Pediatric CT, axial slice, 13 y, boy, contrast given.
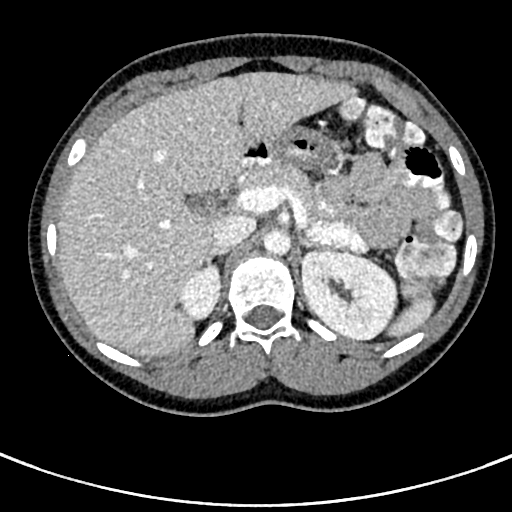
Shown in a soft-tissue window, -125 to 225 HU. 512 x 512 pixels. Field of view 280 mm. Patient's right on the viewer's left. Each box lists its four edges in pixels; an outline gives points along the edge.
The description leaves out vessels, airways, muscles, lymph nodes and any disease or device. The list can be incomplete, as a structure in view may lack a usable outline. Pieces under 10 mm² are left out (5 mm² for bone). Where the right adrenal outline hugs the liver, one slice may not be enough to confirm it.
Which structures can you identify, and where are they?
- Liver: outline (264, 72) (310, 76) (353, 86) (359, 91) (248, 143) (241, 150) (233, 169) (215, 190) (186, 196) (185, 206) (191, 214) (199, 218) (215, 216) (216, 219) (209, 247) (198, 268) (183, 281) (178, 293) (179, 309) (194, 327) (193, 337) (184, 347) (164, 357) (146, 358) (126, 353) (99, 339) (76, 309) (64, 284) (57, 255) (60, 206) (81, 160) (110, 125) (142, 104) (227, 76); area 117.8 cm²
- Right kidney: left=180, top=264, right=220, bottom=320; area 4.9 cm²
- Gallbladder: left=187, top=194, right=216, bottom=216; area 1.7 cm²
- Right adrenal: left=204, top=246, right=218, bottom=264
- Duodenum: outline (269, 137) (271, 138) (271, 161) (264, 163) (249, 172) (243, 180) (241, 191) (236, 196) (232, 198) (222, 197) (219, 191) (224, 182) (236, 169) (243, 152) (252, 144); area 3.9 cm²
- Pancreas: outline (273, 162) (287, 164) (301, 170) (306, 174) (309, 180) (313, 199) (313, 205) (309, 211) (306, 209) (298, 194) (287, 186) (244, 186) (244, 182) (249, 174); area 4.6 cm²
- Vertebral canal: left=248, top=305, right=278, bottom=329
- Stomach: outline (293, 125) (310, 128) (335, 141) (342, 148) (344, 154) (339, 168) (332, 173) (326, 174) (276, 159) (272, 154) (273, 138); area 7.6 cm²
- Left kidney: outline (314, 250) (338, 251) (362, 257) (393, 279) (397, 305) (392, 317) (377, 335) (364, 340) (352, 339) (325, 324) (310, 309) (302, 290) (301, 265) (304, 255); area 19.8 cm²
- Small bowel: outline (406, 145) (429, 147) (436, 154) (443, 172) (444, 183) (435, 191) (436, 209) (431, 222) (436, 240) (425, 240) (412, 230) (399, 240) (394, 249) (360, 255) (305, 236) (306, 224) (316, 204) (312, 183) (335, 174) (348, 173) (352, 167) (351, 156) (367, 150) (378, 150) (387, 166); area 32.9 cm²
- Large bowel: outline (355, 96) (381, 105) (399, 117) (415, 123) (423, 130) (426, 142) (423, 144) (406, 143) (390, 159) (384, 150) (372, 147) (366, 142) (359, 125) (347, 122) (338, 113) (338, 104); outline (443, 188) (451, 191) (450, 209) (458, 211) (463, 218) (461, 236) (454, 244) (457, 253) (456, 262) (441, 290) (427, 297) (407, 301) (400, 293) (394, 254) (402, 240) (413, 232) (426, 243) (440, 240) (434, 227) (434, 220) (438, 211) (437, 192); area 21.0 cm²
- Spleen: outline (433, 297) (436, 298) (436, 303) (429, 316) (419, 327) (400, 337) (385, 338) (383, 336) (383, 333) (391, 322) (406, 306) (414, 302); area 3.4 cm²
- Bone: left=47, top=224, right=56, bottom=254; left=68, top=140, right=85, bottom=165; outline (98, 343) (102, 343) (116, 349) (119, 352) (135, 360) (139, 364) (125, 364) (108, 357) (98, 348); left=199, top=322, right=221, bottom=345; outline (259, 257) (278, 261) (287, 269) (293, 287) (290, 325) (299, 336) (297, 339) (291, 333) (276, 337) (271, 342) (268, 353) (259, 342) (244, 340) (237, 334) (233, 338) (233, 345) (230, 345) (232, 333) (237, 326) (236, 315) (229, 299) (232, 276) (240, 264) with a hole (259, 303) (273, 305) (282, 309) (286, 315) (267, 330) (256, 329) (247, 324) (241, 316); left=309, top=320, right=335, bottom=340; outline (417, 333) (421, 333) (423, 335) (422, 338) (413, 347) (392, 356) (388, 357) (384, 355) (396, 344); left=449, top=147, right=464, bottom=174; left=463, top=235, right=476, bottom=274
- Body surface (skin): outline (241, 32) (321, 34) (353, 40) (384, 52) (408, 68) (437, 97) (473, 145) (487, 175) (495, 212) (495, 246) (489, 278) (475, 312) (434, 365) (397, 393) (371, 405) (328, 413) (263, 405) (215, 417) (160, 411) (119, 393) (91, 373) (60, 340) (38, 300) (28, 260) (30, 205) (50, 153) (88, 99) (117, 70) (149, 52) (182, 42)